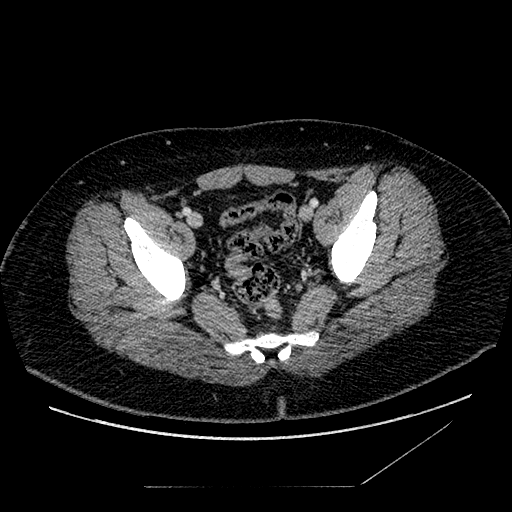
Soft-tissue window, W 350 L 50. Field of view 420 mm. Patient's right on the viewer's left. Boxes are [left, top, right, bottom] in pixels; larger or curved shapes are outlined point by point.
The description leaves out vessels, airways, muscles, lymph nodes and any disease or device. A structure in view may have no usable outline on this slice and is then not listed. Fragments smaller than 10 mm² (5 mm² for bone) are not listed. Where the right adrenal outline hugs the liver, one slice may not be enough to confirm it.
Transverse CT slice, 16-year-old boy, with intravenous and oral contrast.
On this slice:
Large intestine at outline 278,188 287,190 295,198 298,226 296,238 286,248 271,253 266,260 226,272 223,265 230,255 227,246 229,240 238,232 258,223 252,221 237,227 225,227 220,221 222,212 264,198. Rectum: [234, 261, 284, 318]. Skeleton: outline 128,218 136,221 147,235 164,251 180,260 183,266 185,284 182,293 176,299 167,299 142,274 132,253 132,242 124,227 124,223; outline 268,334 274,334 281,337 294,334 314,334 317,338 311,345 301,345 297,343 290,343 287,341 283,341 273,347 265,347 259,345 256,347 256,349 263,356 263,359 261,361 256,361 252,357 249,350 244,350 240,353 231,353 226,348 229,344 242,342 246,340 255,340; [279, 347, 290, 359]; outline 371,192 377,198 372,218 375,225 373,247 364,266 356,277 351,281 343,281 337,276 332,266 332,247 351,222 365,197. Outer skin contour at outline 294,118 360,124 400,136 456,165 498,201 510,221 510,290 497,338 488,350 466,366 384,403 335,417 267,425 198,425 141,417 79,397 30,372 14,338 2,296 1,256 32,207 68,167 102,146 143,132 238,126.